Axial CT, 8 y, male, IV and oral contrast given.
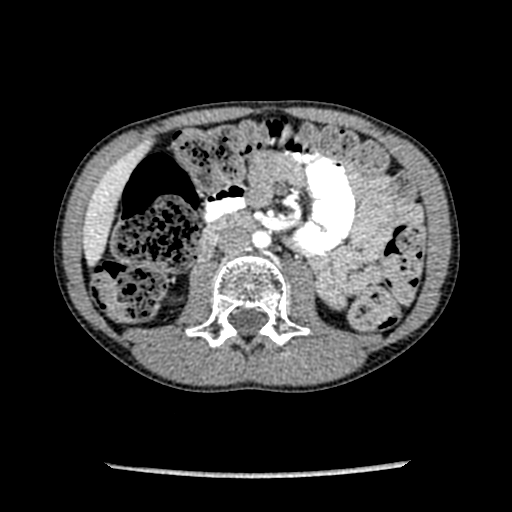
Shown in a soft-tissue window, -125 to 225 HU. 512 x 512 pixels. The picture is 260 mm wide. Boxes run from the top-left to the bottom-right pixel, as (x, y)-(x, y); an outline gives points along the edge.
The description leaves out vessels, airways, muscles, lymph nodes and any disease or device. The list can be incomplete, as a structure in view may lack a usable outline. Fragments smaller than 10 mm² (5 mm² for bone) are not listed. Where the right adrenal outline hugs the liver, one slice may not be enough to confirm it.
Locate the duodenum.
Outline (245, 211) (248, 211) (251, 214) (256, 224) (256, 227) (252, 230) (247, 230) (238, 226) (231, 226) (221, 230) (217, 234) (211, 256) (207, 260) (199, 260) (198, 254) (200, 242) (202, 234) (206, 227) (216, 220).
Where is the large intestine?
Outline (244, 118) (255, 124) (261, 142) (259, 146) (251, 146) (241, 152) (240, 178) (237, 181) (221, 181) (207, 194) (200, 210) (201, 231) (195, 258) (181, 271) (148, 322) (112, 324) (92, 302) (89, 281) (92, 269) (106, 255) (116, 216) (136, 168) (148, 153) (163, 146) (172, 134); outline (399, 221) (414, 226) (423, 241) (424, 271) (420, 287) (393, 330) (355, 328) (348, 319) (347, 307) (373, 284) (390, 276) (379, 258) (391, 229).
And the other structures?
- Liver: outline (148, 140) (151, 141) (149, 146) (131, 171) (113, 208) (101, 253) (96, 261) (89, 264) (83, 243) (84, 223) (92, 198) (114, 164) (130, 150)
- Small intestine: outline (268, 115) (330, 120) (355, 128) (393, 159) (417, 194) (421, 219) (399, 213) (384, 226) (375, 240) (373, 257) (383, 272) (336, 305) (324, 305) (307, 269) (296, 258) (278, 249) (306, 218) (307, 201) (300, 190) (291, 191) (279, 203) (235, 209) (204, 223) (204, 209) (209, 196) (222, 185) (242, 185) (246, 180) (247, 162) (265, 151) (265, 119)
- Bones: outline (243, 256) (262, 258) (277, 269) (286, 285) (286, 317) (294, 325) (298, 323) (307, 328) (308, 333) (293, 335) (279, 344) (260, 331) (269, 320) (267, 312) (259, 305) (247, 307) (244, 303) (235, 306) (227, 315) (228, 323) (236, 332) (219, 345) (211, 346) (200, 335) (188, 335) (191, 328) (201, 326) (212, 314) (215, 277) (222, 266)
- Skin surface: outline (233, 100) (314, 100) (359, 110) (412, 136) (434, 156) (445, 174) (459, 231) (459, 264) (451, 295) (437, 320) (419, 340) (362, 377) (335, 387) (307, 392) (197, 392) (177, 389) (141, 375) (112, 356) (83, 329) (66, 304) (54, 267) (54, 232) (65, 190) (84, 156) (102, 138) (126, 124) (187, 106)